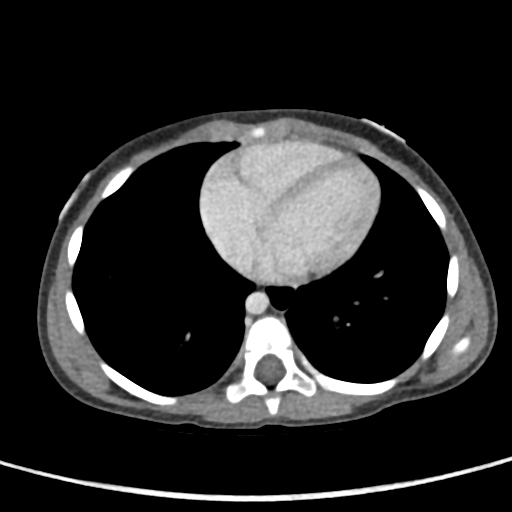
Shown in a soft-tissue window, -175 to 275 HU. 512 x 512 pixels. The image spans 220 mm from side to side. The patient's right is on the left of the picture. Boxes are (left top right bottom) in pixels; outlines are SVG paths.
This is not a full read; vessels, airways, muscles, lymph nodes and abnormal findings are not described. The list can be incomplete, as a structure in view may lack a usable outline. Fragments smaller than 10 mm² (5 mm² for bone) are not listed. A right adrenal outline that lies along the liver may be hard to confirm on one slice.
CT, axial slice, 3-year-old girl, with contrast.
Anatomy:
- Right lung: outline M221 142L233 143L234 146L219 155L205 171L199 185L197 211L203 232L215 252L233 271L253 285L243 300V336L233 359L216 380L196 391L165 395L139 385L115 369L98 352L86 330L74 294V268L82 247L84 229L92 215L137 170L177 148Z with a hole M189 328L192 337L179 350L177 347Z; area 55.3 cm²
- Heart: outline M280 141L315 142L341 150L362 163L374 175L379 187L375 214L355 251L333 270L305 281L270 282L239 272L212 243L200 211L204 178L219 158L246 146Z; area 37.4 cm²
- Vertebral canal: outline M265 357H274L282 365V375L275 382H263L258 378L256 374V368L259 361Z
- Esophagus: outline M272 283L290 285L295 289V296L292 303L283 312L276 311L272 307L264 290V286L266 284Z; area 1.3 cm²
- Left lung: outline M367 159L383 164L406 181L419 196L447 250V273L443 312L418 356L388 379L363 383L327 375L315 366L288 326L286 313L290 306L285 309L275 307L267 290L271 287L290 288L295 297L301 286L329 278L359 253L382 208V184Z with a hole M334 312L340 316L342 324L335 338L331 323Z; area 37.4 cm²
- Bone: (66 292 83 332); (68 227 81 264); (102 168 131 197); outline M102 364H105L141 388L158 396L172 398L175 401L170 404L154 403L129 392L106 374L102 368Z; outline M267 317L277 319L285 327L290 338V344L287 348L291 350L297 368L314 382L315 392L308 396L296 389L278 391L277 386L287 371L283 361L278 356L274 353H266L256 362L253 371L254 378L265 387L266 392L264 394H248L239 401L232 402L227 396V390L230 386L239 385L244 378L246 341L250 329L257 321Z; (266 398 279 414); outline M303 357L309 366L318 374L334 380L356 384H376L392 380L395 381L391 387L377 394H347L334 391L325 388L317 380L315 374L303 362Z; (418 188 445 227); (424 316 448 358); (447 256 458 295); (454 338 468 352)
- Body surface (skin): outline M266 108L323 110L369 120L399 136L432 167L461 208L493 283L497 328L489 354L472 375L446 391L399 403L360 419L311 427L210 429L172 425L118 415L77 399L50 370L42 352L37 323L46 256L56 225L71 196L98 163L123 144L147 132L204 114Z